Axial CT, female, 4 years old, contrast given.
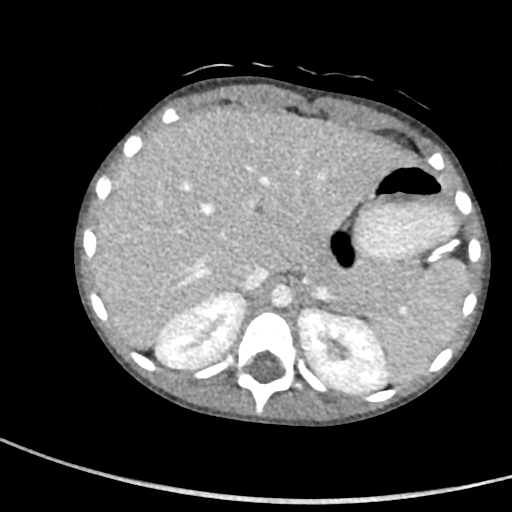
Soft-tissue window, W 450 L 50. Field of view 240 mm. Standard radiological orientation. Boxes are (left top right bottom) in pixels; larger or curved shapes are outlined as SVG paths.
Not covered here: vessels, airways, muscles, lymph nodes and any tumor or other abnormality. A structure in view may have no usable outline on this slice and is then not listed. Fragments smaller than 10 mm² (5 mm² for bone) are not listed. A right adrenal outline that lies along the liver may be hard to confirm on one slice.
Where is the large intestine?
At (421 238 459 263).
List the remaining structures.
Spinal canal: outline M262 353H268L273 355L276 357L280 364L279 374L275 379L269 382L257 381L250 373L251 361L254 357Z
Liver: outline M224 110L280 113L321 120L392 146L416 161L399 163L382 173L342 222L306 250L292 266L280 272L255 267L239 286L216 291L173 315L147 349H135L119 335L96 282V236L102 211L122 170L155 135L194 116Z
Spleen: outline M447 258L461 262L468 275L467 291L453 336L421 373L402 383H393L388 378L385 354L370 320L400 306L427 269L438 260Z
Stomach: outline M402 164L424 166L442 179L457 207V231L445 242L407 259L393 262L366 259L354 246L356 217L374 184L386 172Z
Pancreas: outline M320 243L327 247L333 260L345 269L374 270L390 264L415 262L421 265L422 271L412 290L400 303L377 315L341 311L333 306L332 296L309 279L302 266L303 255Z
Small intestine: outline M343 228L348 229L351 233V240L355 253L363 260L378 263L379 265L377 267H345L340 265L335 260L328 245V238L335 231Z
Right kidney: outline M222 292H236L245 301L239 330L225 353L211 364L191 369H176L161 363L155 354V344L162 329L178 314Z
Left kidney: outline M305 308L364 321L382 351L386 368L385 384L372 391L345 392L324 383L313 371L302 351L298 317Z
Skeleton: (83 229 95 258); (90 293 107 320); (96 176 111 200); (124 136 142 158); (131 352 155 370); (162 108 178 123); (195 355 233 378); outline M264 314L278 315L288 325L295 356L290 385L284 390L274 391L266 400L261 411L258 412L252 392L238 383L239 375L242 373L248 374L258 383L266 384L283 377L286 373L281 360L268 349L257 352L241 367L239 368L237 365L238 348L246 328L252 321Z; (298 359 325 391); (366 390 395 402); (428 153 444 169); (429 348 451 371); (455 191 471 214); (462 293 476 316); (469 239 480 261)
Outer skin contour: outline M248 74L361 96L410 114L450 148L478 202L489 239L490 274L484 308L473 337L457 362L439 381L407 403L380 415L344 425L304 427L235 421L193 411L155 393L128 373L102 342L82 304L74 271V233L82 198L102 160L145 112L176 88L211 76Z